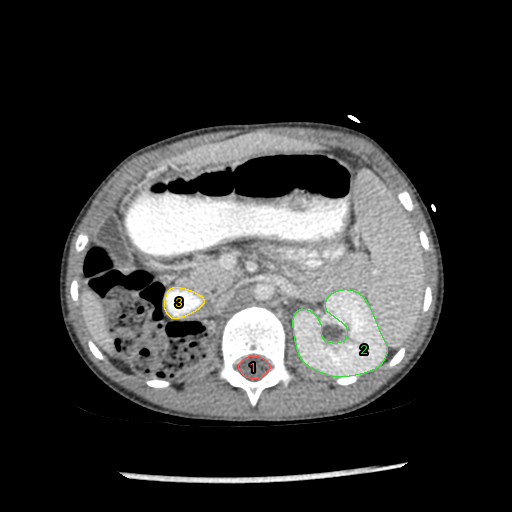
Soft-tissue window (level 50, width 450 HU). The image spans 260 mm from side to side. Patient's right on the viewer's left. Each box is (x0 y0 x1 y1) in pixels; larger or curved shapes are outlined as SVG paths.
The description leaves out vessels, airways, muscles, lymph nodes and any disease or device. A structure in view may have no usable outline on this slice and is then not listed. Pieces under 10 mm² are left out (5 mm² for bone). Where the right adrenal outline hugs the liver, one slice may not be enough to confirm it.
Transverse CT slice, girl aged 7, with intravenous and oral contrast.
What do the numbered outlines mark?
1: vertebral canal
2: left kidney
3: duodenum
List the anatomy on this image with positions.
The vertebral canal is at (238 356 270 378). The liver is at outline M83 290H89L92 292L101 304L107 339L110 347V353L105 351L95 341L86 326L81 301V293Z; outline M249 132H264L286 136L320 144L329 149L265 150L224 161L184 165H158L154 163L196 146L220 142Z. Gallbladder: outline M110 212H113L116 215L132 256V261L127 267L118 266L112 256V252L110 249L104 245L99 244L94 239V233L97 226L103 218Z. Spleen at outline M362 168L380 179L405 214L416 234L423 258L424 290L417 319L409 336L396 347L390 346L386 340L369 302L370 292L381 271L371 259L372 252L364 242L354 208L353 183Z. Stomach: outline M290 151L325 152L351 169V212L347 227L339 237L320 243L242 239L165 260L145 259L131 247L123 228L124 211L132 197L152 181L253 154Z. Pancreas: (177 267 232 295); outline M353 252L366 254L371 263L372 280L367 291L361 292L352 288H339L330 291L322 299H313L300 292L299 286L301 284L320 278L341 262L348 254Z. Duodenum at (164 287 204 318). The small bowel is at (256 241 346 281). The large bowel is at outline M90 244L106 248L121 270L143 266L174 274L162 300L163 311L170 319L213 318L219 321L215 338L216 369L212 375L181 386L160 378L143 377L118 357L110 344L103 304L98 295L80 281L82 255Z. Left kidney: outline M343 289L353 290L364 297L387 345V353L375 369L349 376H331L302 361L294 341L292 319L297 310H310L317 316L321 324V335L326 341H342L347 335V329L326 311L325 301L331 293Z. The bone is at (70 280 78 300); (76 234 87 251); (88 341 102 359); (147 379 168 388); outline M253 306L266 309L280 323L284 333L283 366L289 376L286 383L281 379L274 385L265 387L253 405L243 388L232 385L221 376L224 368L222 340L226 324L236 313Z with a hole M249 353L264 355L274 365L271 371L256 382L248 381L232 368V364L238 358Z; (337 376 356 385); (389 348 404 366); (398 192 412 210); (419 231 428 249); (423 287 431 311). Body surface (skin): outline M273 122H316L349 127L375 141L397 162L425 204L439 244L443 296L433 334L415 364L393 387L371 403L334 417L296 423L211 421L174 417L138 405L109 387L89 368L66 328L60 300V274L70 230L96 188L134 152L200 128Z.